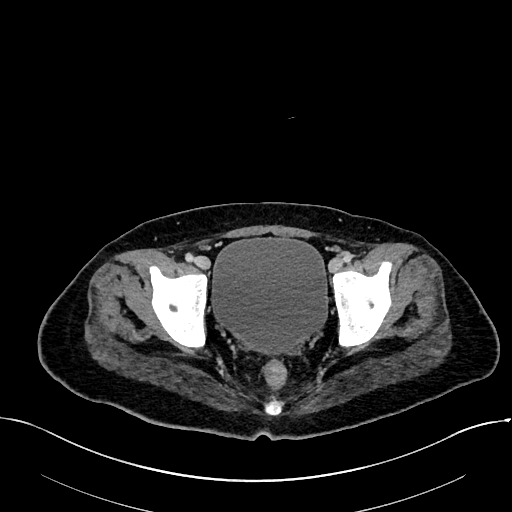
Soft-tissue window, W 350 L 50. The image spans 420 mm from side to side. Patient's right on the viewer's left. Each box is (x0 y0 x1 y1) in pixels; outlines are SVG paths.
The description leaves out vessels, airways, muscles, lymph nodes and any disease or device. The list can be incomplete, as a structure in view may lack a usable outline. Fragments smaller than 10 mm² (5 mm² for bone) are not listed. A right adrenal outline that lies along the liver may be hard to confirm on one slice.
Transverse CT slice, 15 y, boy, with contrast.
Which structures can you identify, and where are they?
- Right femoral head: (169 298 180 312)
- Urinary bladder: outline M260 237L306 242L319 252L325 269V322L288 353L257 351L223 326L213 311L212 281L218 254L233 242Z
- Rectum: (261 358 287 391)
- Left femoral head: (362 294 374 309)
- Other bones: outline M152 266H155L167 278H178L189 274H202L206 277L203 309L205 340L202 345L186 346L181 344L161 324L152 305L153 288L150 273Z with a hole M172 297H177L181 301V308L177 313H172L168 309V302Z; (267 405 279 413); outline M383 262H389L391 266L388 275L390 305L382 322L368 340L355 345H342L339 342L340 319L333 277L337 273L346 271H355L371 277L378 272Z with a hole M366 293L375 302L371 310H368L361 302L362 296Z
- Outer skin contour: outline M236 202L316 204L382 220L418 234L465 279L487 313L499 341L495 367L482 379L400 413L307 439H232L155 425L117 407L81 397L45 370L38 356V332L44 316L60 293L101 248L149 220L193 208Z